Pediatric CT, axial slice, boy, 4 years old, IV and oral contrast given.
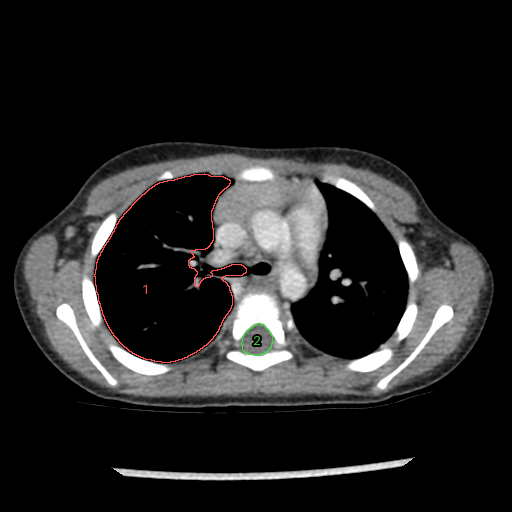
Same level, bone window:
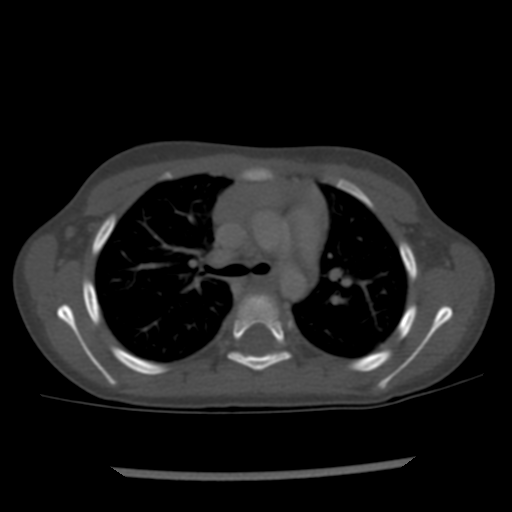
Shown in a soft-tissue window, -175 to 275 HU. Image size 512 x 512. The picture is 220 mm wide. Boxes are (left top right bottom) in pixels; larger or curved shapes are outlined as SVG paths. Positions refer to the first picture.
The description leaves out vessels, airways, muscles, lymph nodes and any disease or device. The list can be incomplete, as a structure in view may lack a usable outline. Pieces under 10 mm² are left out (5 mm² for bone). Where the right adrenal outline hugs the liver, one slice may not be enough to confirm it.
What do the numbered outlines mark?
1: right lung
2: spinal canal
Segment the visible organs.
| Structure | Location |
|---|---|
| Spinal canal | (241 323 272 355) |
| Right lung | outline M204 173L223 176L230 183L218 195L211 211L212 242L205 249L191 251L194 257L188 264L197 271L194 284L197 286L203 278L211 276L212 270L231 264L243 265L246 272L221 278L229 286L232 305L206 345L175 361L145 359L124 347L109 329L96 292V262L119 219L149 188L159 182Z |
| Left lung | outline M326 184L352 196L377 218L397 248L407 279L405 304L394 329L371 351L359 357H342L315 346L301 333L292 312L293 305L304 299L320 278V257L330 226L328 204L320 188Z with a hole M333 267H340L349 275L352 284L345 288L338 281L332 282L326 275Z with a hole M333 294L341 296L345 302L332 304L329 297Z |
| Thymus | (214 179 300 222) |
| Esophagus | (253 274 278 289) |
| Skeleton | outline M62 304H67L72 309L77 328L87 347L104 369L116 381L115 384H111L106 379L88 357L71 328L57 316L56 310Z; (82 278 100 325); (92 215 115 254); outline M111 346H116L141 360L164 366L167 368V370L162 373L154 375L138 373L119 361L110 349Z; (162 172 171 177); outline M280 351L288 352L291 355V357L286 360L270 365L262 370H254L250 367L235 362L227 356L230 352H240L244 355L249 354L261 356L267 353Z; outline M249 294H265L274 301L278 311L277 319L281 322V328L283 330L284 342L282 344L278 343L269 329L260 322L252 324L240 338L236 339L233 336V326L234 321L237 318L239 306L243 299Z; (241 168 272 180); outline M340 178L358 187L369 198L373 204V207L369 206L350 192L338 187L336 185V182Z; outline M384 349L390 350L391 355L387 361L377 368L370 371H358L351 369L349 367V365L352 362Z; outline M443 305H448L452 309L453 314L451 318L442 324L433 333L414 358L394 375L384 388L378 387V383L397 369L419 345L428 332L436 312Z; (398 304 417 339); (400 242 418 280) |
| Outer skin contour | outline M159 142H203L258 148L341 147L364 151L391 162L410 178L431 209L481 253L489 267L492 299L474 345L462 361L440 380L376 404L156 407L113 401L84 390L46 357L31 336L16 299V263L30 237L69 202L98 168L127 150Z |